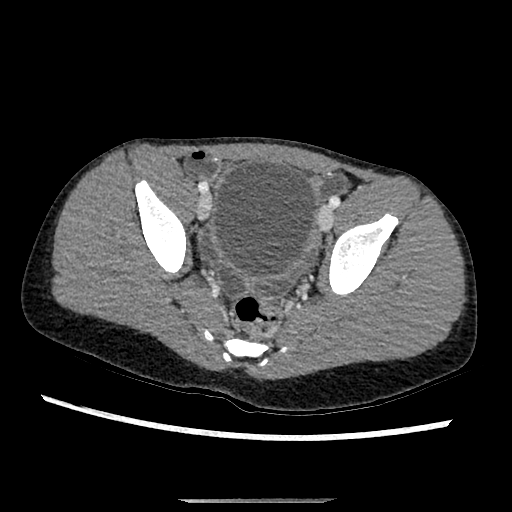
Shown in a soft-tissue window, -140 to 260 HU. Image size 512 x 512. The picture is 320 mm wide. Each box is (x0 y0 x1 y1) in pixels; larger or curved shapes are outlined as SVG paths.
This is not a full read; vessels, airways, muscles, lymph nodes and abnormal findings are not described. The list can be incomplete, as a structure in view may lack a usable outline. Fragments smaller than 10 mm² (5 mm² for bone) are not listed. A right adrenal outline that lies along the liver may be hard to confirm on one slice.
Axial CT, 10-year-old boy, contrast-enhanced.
Anatomy:
| Label | Position |
|---|---|
| Small bowel | outline M193 150H205L218 158L232 160L235 162L220 174L212 187L205 181L194 179L189 177L185 173L183 168V160L185 156Z; outline M209 220L210 238L213 249L226 264L237 273L248 279V290L245 293L231 299H227L225 297L198 255L196 235L199 229Z; area 10.9 cm² |
| Bladder | outline M254 159L275 160L299 170L310 179L318 198L313 230L301 259L286 274L269 280L252 278L233 268L218 253L212 237V208L219 179L231 167Z; area 40.6 cm² |
| Rectum | (230 294 284 338); area 7.3 cm² |
| Large bowel | outline M316 228L320 230L322 240L319 254L314 266L302 276L290 291L283 297L277 299H265L255 296L250 291L251 281H275L291 273L304 258Z; (313 171 351 197); area 8.8 cm² |
| Bone | outline M142 180H145L156 197L175 215L184 230L186 249L183 262L176 272L165 270L158 263L145 241L135 194V186Z; (204 331 212 340); (223 353 230 361); (225 339 268 356); (260 359 267 365); (281 347 286 351); outline M387 213L396 217L398 222L382 244L380 253L370 272L353 291L337 294L332 290L329 282L330 259L335 243L348 230L377 221Z |
| Body surface (skin) | outline M219 136H256L304 142L405 172L422 183L459 224L473 263L477 331L473 350L464 365L415 389L371 403L321 411H274L253 407L211 391L152 381L69 349L37 332L22 307V281L40 227L72 177L104 152L131 140Z |